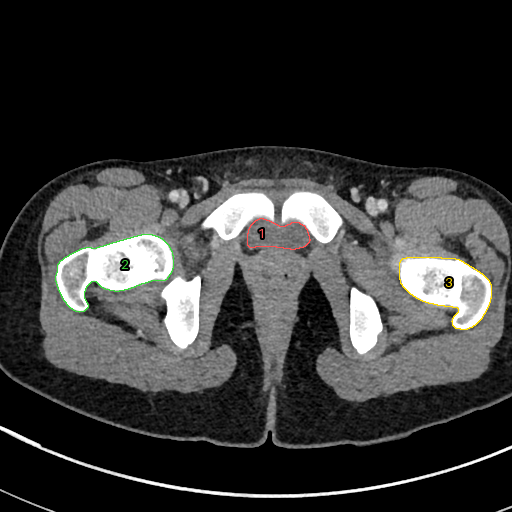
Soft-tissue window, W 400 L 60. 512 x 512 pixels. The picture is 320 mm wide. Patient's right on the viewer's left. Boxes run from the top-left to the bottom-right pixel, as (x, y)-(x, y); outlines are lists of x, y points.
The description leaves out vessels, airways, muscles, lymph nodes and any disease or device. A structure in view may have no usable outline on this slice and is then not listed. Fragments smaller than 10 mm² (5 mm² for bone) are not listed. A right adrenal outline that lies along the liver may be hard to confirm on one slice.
Transverse CT slice, 12-year-old female, contrast given.
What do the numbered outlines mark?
1: urinary bladder
2: right proximal femur
3: left proximal femur
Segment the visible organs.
Right proximal femur: outline (141, 234) (158, 236) (169, 245) (173, 255) (173, 268) (167, 279) (152, 280) (119, 291) (105, 289) (92, 281) (84, 292) (88, 304) (84, 311) (75, 311) (66, 304) (55, 281) (60, 260) (81, 248) (95, 248). Urinary bladder: (247, 218)-(310, 249). Left proximal femur: outline (406, 257) (455, 258) (482, 273) (491, 284) (490, 302) (482, 318) (467, 329) (455, 328) (451, 321) (458, 311) (456, 307) (428, 303) (410, 294) (399, 279) (399, 262). Other bones at (161, 276)-(200, 348); outline (242, 193) (263, 194) (273, 204) (273, 219) (264, 215) (254, 216) (243, 226) (235, 237) (227, 240) (220, 237) (213, 227) (205, 227) (203, 225) (208, 216) (226, 200) (236, 194); (282, 192)-(341, 243); (349, 288)-(382, 354); (452, 308)-(457, 314). Skin surface: outline (248, 146) (293, 146) (393, 166) (448, 168) (469, 174) (509, 198) (510, 401) (401, 439) (373, 445) (287, 449) (268, 443) (256, 447) (223, 447) (151, 439) (121, 431) (50, 403) (1, 373) (1, 238) (26, 203) (44, 185) (69, 170) (100, 160) (156, 160).